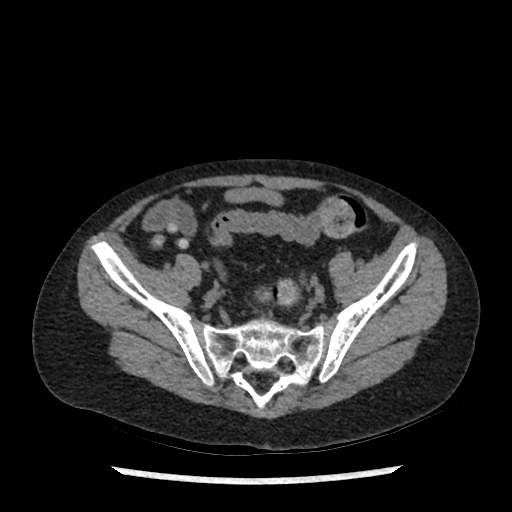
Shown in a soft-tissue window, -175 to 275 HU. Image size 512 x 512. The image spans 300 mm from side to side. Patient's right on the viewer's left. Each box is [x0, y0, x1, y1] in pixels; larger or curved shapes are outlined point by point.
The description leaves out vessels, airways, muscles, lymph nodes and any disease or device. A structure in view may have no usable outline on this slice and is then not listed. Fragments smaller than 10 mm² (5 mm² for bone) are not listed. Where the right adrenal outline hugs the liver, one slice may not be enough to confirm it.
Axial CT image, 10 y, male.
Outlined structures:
- Small intestine: [142, 197, 197, 237]; [204, 219, 209, 234]; [211, 257, 227, 283]
- Large intestine: [147, 234, 165, 250]; [166, 222, 177, 234]; [175, 237, 188, 249]; outline 334,194 353,196 362,204 368,218 368,226 364,230 354,231 342,238 321,233 315,242 307,247 293,240 285,240 278,234 266,236 258,232 233,232 230,235 233,243 221,249 212,248 207,239 211,233 210,221 216,214 237,208 259,212 276,209 303,217 325,198; outline 302,268 304,268 306,271 306,277 301,298 297,302 288,306 275,306 268,302 260,301 255,296 254,292 258,285 272,284 283,278 290,278 295,281 298,278 298,275
- Urinary bladder: [224, 187, 284, 205]
- Skeleton: outline 99,242 105,242 113,250 134,279 151,296 179,308 189,316 189,322 211,373 211,384 204,382 195,372 179,342 162,320 111,278 92,247; outline 252,321 268,321 304,333 319,326 323,329 321,354 306,381 289,383 275,392 261,407 246,389 231,379 220,381 216,367 205,347 206,326 227,330 with a hole 212,331 233,334 236,349 226,355 220,355 216,360 209,350 211,345 209,335 with a hole 311,333 320,339 319,352 311,363 299,365 295,357 287,351 294,340 with a hole 243,351 248,358 248,365 240,372 231,374 228,365 with a hole 284,354 297,366 292,375 286,375 275,366 277,359 with a hole 261,368 272,371 280,378 266,394 259,396 243,379 242,374; outline 412,243 415,246 415,254 407,277 368,318 346,350 337,370 322,381 320,374 328,353 332,333 338,322 338,315 350,305 370,294 401,251
- Outer skin contour: outline 243,158 320,162 368,178 420,206 453,237 476,281 480,319 469,365 455,391 438,408 411,425 366,441 274,452 201,445 151,433 73,407 49,390 34,360 34,311 48,272 77,229 110,199 144,180 191,164